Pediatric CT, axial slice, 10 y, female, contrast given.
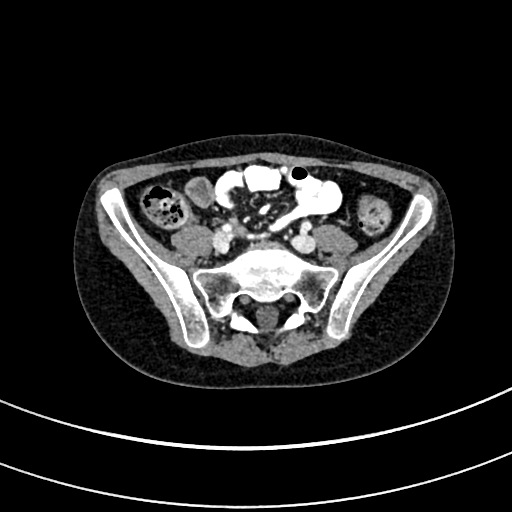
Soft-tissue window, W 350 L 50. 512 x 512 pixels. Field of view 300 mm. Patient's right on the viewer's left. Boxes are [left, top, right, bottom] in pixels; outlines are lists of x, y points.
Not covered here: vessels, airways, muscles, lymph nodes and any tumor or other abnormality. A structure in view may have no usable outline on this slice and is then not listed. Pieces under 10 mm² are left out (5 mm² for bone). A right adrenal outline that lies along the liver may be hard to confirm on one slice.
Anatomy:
Large intestine: outline 154,185 172,188 185,197 193,215 193,219 188,225 179,229 164,229 153,223 144,214 140,206 140,196 146,188; outline 364,194 372,194 382,199 391,210 391,220 389,224 377,235 367,235 359,227 357,222 357,205 360,197. Small intestine: outline 250,165 272,168 281,165 303,166 314,178 335,182 341,191 341,203 331,213 294,219 273,235 243,239 234,232 229,218 236,217 249,233 256,234 264,232 270,224 296,205 294,188 283,175 278,189 250,191 235,186 226,193 235,205 230,209 215,201 206,208 198,207 186,194 185,184 196,176 205,176 215,185 225,172 231,169 243,171; [259, 203, 270, 214]. Skeleton at outline 114,188 118,190 133,226 147,247 161,260 180,268 187,276 207,326 208,339 203,345 197,347 186,341 174,305 164,287 149,265 126,241 104,208 101,198 107,191; outline 252,250 283,250 311,265 331,268 336,271 337,277 320,307 315,311 306,311 303,321 296,327 285,327 286,321 298,311 302,302 293,291 269,301 239,293 227,314 220,317 214,315 194,282 194,274 200,270 225,266; [231, 315, 255, 332]; outline 418,195 426,198 431,205 429,218 392,254 365,285 351,315 347,334 338,338 332,336 328,332 328,323 332,306 346,274 352,267 377,255 394,238 412,202. Outer skin contour at outline 277,132 332,140 409,164 437,181 451,212 455,257 449,292 435,324 413,349 392,365 364,377 329,385 202,389 168,383 137,371 100,338 78,294 72,248 76,221 86,191 104,169 123,160 216,136.